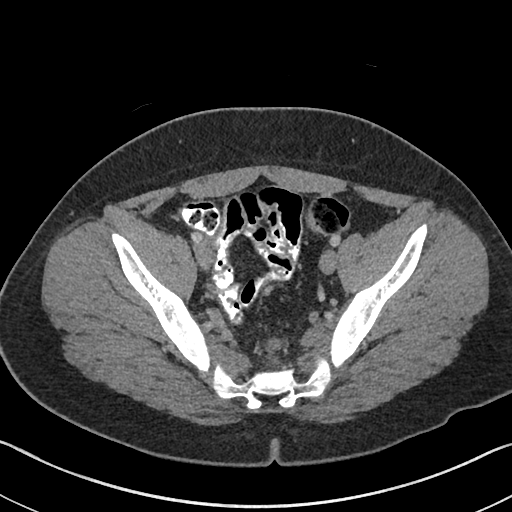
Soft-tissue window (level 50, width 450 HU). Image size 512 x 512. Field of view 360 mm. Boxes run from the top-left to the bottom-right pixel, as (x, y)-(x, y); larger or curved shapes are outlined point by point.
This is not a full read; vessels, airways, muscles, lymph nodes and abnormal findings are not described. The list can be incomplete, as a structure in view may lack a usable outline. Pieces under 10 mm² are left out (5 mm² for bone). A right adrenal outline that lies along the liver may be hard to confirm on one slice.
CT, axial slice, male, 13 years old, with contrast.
Anatomy:
Small intestine: outline (265, 186) (285, 188) (302, 196) (300, 252) (292, 276) (286, 281) (267, 283) (237, 325) (225, 315) (210, 286) (216, 255) (208, 238) (220, 229) (221, 211) (229, 198) with a hole (262, 218) (269, 224) (266, 227) (259, 223) with a hole (240, 234) (254, 245) (270, 267) (268, 274) (258, 274) (245, 284) (234, 280) (235, 271) (228, 260) (229, 245)
Large intestine: outline (196, 200) (211, 201) (214, 203) (219, 212) (219, 226) (217, 231) (212, 235) (207, 235) (205, 232) (201, 230) (195, 230) (190, 228) (182, 218) (180, 212) (182, 205) (185, 202); outline (315, 196) (333, 196) (348, 206) (350, 210) (350, 220) (349, 227) (346, 231) (342, 231) (330, 237) (325, 237) (307, 227) (304, 223) (304, 215) (308, 205)
Rectum: outline (269, 336) (277, 336) (281, 338) (283, 342) (283, 347) (280, 351) (281, 364) (278, 367) (270, 367) (266, 365) (263, 360) (263, 340) (264, 338)
Skeleton: outline (113, 234) (123, 237) (146, 269) (183, 302) (203, 336) (209, 358) (206, 371) (201, 370) (184, 356) (165, 332) (148, 301) (129, 282) (123, 272) (112, 239); outline (321, 360) (324, 360) (329, 368) (329, 379) (324, 385) (323, 390) (316, 396) (297, 397) (291, 406) (284, 407) (279, 402) (288, 396) (290, 393) (288, 389) (278, 393) (252, 391) (253, 397) (261, 403) (257, 408) (250, 408) (247, 405) (248, 399) (245, 396) (221, 397) (214, 387) (214, 372) (217, 366) (238, 386) (248, 383) (258, 374) (289, 370) (291, 370) (293, 381) (298, 385) (304, 385) (317, 369); outline (424, 224) (426, 234) (416, 266) (410, 276) (386, 300) (355, 350) (336, 366) (332, 361) (331, 346) (340, 318) (358, 292) (373, 285) (391, 269) (412, 234)
Outer skin contour: outline (250, 106) (320, 108) (368, 120) (439, 162) (472, 192) (511, 247) (510, 395) (462, 411) (430, 431) (361, 457) (314, 465) (221, 467) (147, 455) (95, 435) (52, 413) (17, 383) (0, 357) (1, 283) (64, 194) (105, 156) (160, 124) (195, 112)